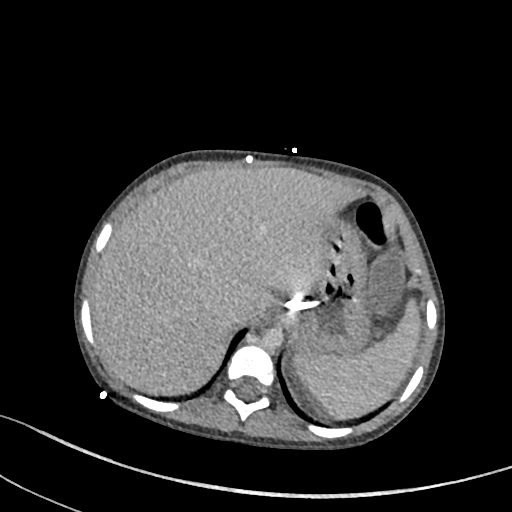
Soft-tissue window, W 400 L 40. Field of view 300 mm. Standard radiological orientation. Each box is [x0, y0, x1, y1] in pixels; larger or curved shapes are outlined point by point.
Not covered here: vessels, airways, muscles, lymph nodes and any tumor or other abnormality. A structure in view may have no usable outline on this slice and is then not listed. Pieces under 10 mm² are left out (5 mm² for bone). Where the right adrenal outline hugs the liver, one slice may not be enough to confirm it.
Axial CT image, boy, 3 years old, with contrast.
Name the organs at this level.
Spinal canal, liver, spleen, stomach and large intestine.
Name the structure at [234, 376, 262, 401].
Spinal canal.
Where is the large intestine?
Outline 365,199 374,200 379,205 388,233 406,269 406,288 401,307 397,314 387,321 376,320 369,309 368,271 371,262 379,253 365,239 353,220 355,205.
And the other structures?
Liver: outline 264,167 297,168 365,193 338,210 325,224 321,235 319,269 313,284 300,291 278,292 271,311 242,325 231,337 213,375 189,393 149,395 114,378 98,354 89,306 96,267 119,223 145,197 182,176 212,169
Spleen: outline 411,296 417,301 420,338 399,387 390,398 367,413 339,420 331,418 300,379 291,362 292,356 298,351 352,355 366,350 397,327
Stomach: outline 336,220 354,227 366,259 369,334 364,346 356,351 315,352 294,343 290,332 276,318 274,308 281,294 301,294 317,283 323,260 324,235
Bones: [82, 304, 91, 339]; [96, 225, 111, 249]; outline 137,396 142,396 158,402 174,404 175,408 170,411 158,411 151,409 142,404 136,398; outline 228,391 231,391 239,400 245,404 257,402 263,398 267,400 267,404 264,407 254,410 245,418 242,418 237,409 226,399 225,395; [229, 346, 272, 384]; [311, 426, 349, 437]; [402, 369, 421, 399]; [426, 302, 435, 326]
Skin surface: outline 196,150 293,153 347,164 386,182 411,210 441,288 445,313 443,346 435,375 422,398 406,416 379,437 341,449 282,449 222,441 186,433 137,415 109,400 107,393 98,387 82,355 74,322 74,290 86,243 107,208 137,177 162,160